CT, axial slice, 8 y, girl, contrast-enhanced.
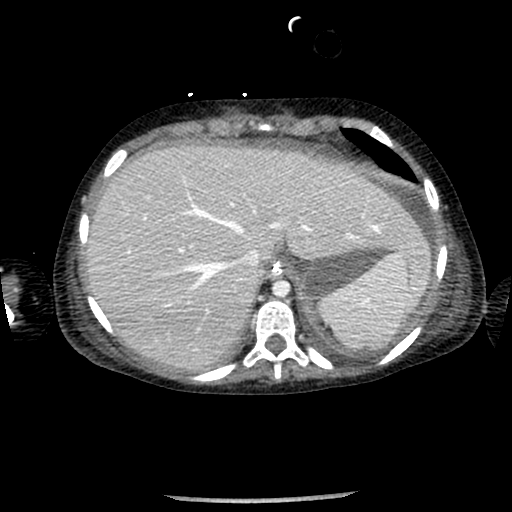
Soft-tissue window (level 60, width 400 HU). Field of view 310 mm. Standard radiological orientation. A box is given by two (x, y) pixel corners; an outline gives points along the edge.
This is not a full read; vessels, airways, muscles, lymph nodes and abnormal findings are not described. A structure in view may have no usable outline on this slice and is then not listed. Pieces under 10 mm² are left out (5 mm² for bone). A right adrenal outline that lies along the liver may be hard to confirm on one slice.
Structures:
[{"structure": "spinal canal", "location": ["(265, 333)-(286, 354)"]},
{"structure": "left lung", "location": ["outline (347, 128) (359, 130) (389, 148) (398, 155) (409, 167) (413, 174) (413, 179) (407, 179) (390, 171) (387, 171) (378, 165) (369, 155) (345, 136) (344, 130)"]},
{"structure": "esophagus", "location": ["(266, 257)-(286, 279)"]},
{"structure": "liver", "location": ["outline (186, 145) (253, 148) (309, 156) (355, 172) (385, 190) (417, 223) (429, 249) (429, 276) (415, 309) (407, 314) (411, 270) (409, 258) (402, 249) (379, 246) (326, 258) (304, 258) (295, 255) (283, 238) (266, 258) (237, 337) (217, 363) (202, 369) (185, 369) (160, 362) (135, 349) (109, 323) (90, 285) (87, 248) (92, 219) (104, 190) (124, 167) (150, 152)"]},
{"structure": "spleen", "location": ["outline (394, 252) (404, 256) (408, 271) (407, 296) (397, 330) (381, 349) (348, 348) (336, 339) (332, 329) (322, 320) (317, 309) (318, 302) (347, 286)"]},
{"structure": "skeleton", "location": ["(6, 306)-(14, 322)", "(79, 214)-(88, 243)", "outline (89, 297) (94, 299) (104, 314) (112, 330) (110, 332) (100, 323) (95, 316) (88, 301)", "outline (120, 150) (123, 150) (126, 153) (123, 161) (112, 173) (108, 176) (105, 176) (104, 171) (108, 162)", "outline (232, 364) (234, 365) (234, 367) (226, 375) (219, 379) (208, 381) (194, 379) (196, 376) (208, 371)", "outline (271, 301) (284, 303) (290, 309) (295, 329) (293, 337) (299, 349) (308, 357) (309, 348) (314, 349) (331, 364) (330, 369) (319, 366) (309, 357) (304, 366) (292, 357) (286, 357) (282, 360) (260, 358) (250, 366) (244, 364) (246, 356) (254, 348) (257, 341) (256, 322) (258, 312) (265, 304) with a hole (274, 332) (282, 335) (287, 344) (287, 347) (277, 357) (264, 347) (266, 338)", "(274, 363)-(281, 378)", "(370, 126)-(391, 145)", "outline (418, 327) (420, 330) (415, 339) (400, 354) (385, 363) (380, 363) (391, 350)", "(424, 180)-(438, 209)", "(436, 246)-(446, 278)"]},
{"structure": "outer skin contour", "location": ["outline (317, 96) (349, 98) (377, 106) (406, 124) (431, 151) (457, 193) (485, 276) (492, 284) (510, 288) (503, 318) (495, 332) (477, 333) (448, 353) (374, 381) (285, 395) (217, 395) (168, 389) (97, 365) (79, 353) (54, 327) (29, 341) (23, 341) (14, 334) (1, 301) (1, 259) (22, 259) (43, 269) (52, 264) (66, 214) (79, 183) (100, 151) (126, 125) (158, 108) (190, 100)"]}]